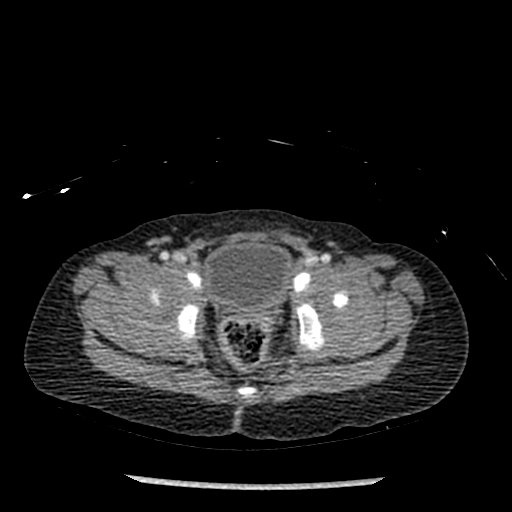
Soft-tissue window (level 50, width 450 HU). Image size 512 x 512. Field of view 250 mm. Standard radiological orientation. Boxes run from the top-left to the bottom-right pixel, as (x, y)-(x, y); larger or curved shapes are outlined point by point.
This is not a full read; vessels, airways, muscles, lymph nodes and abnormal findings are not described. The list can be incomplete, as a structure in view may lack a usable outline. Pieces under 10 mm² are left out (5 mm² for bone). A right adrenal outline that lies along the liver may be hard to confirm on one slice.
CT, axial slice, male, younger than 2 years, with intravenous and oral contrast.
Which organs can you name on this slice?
Head of the right femur, bladder, rectum and head of the left femur.
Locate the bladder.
Outline (250, 242) (278, 246) (289, 254) (291, 271) (282, 296) (273, 305) (252, 311) (235, 311) (215, 305) (205, 288) (206, 258) (224, 245).
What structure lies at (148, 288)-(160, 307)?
Head of the right femur.
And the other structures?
- Rectum: outline (255, 312) (270, 314) (275, 329) (263, 363) (251, 372) (238, 372) (229, 365) (222, 355) (215, 329) (226, 316) (236, 313)
- Head of the left femur: (331, 289)-(348, 307)
- Remaining bones: (178, 305)-(197, 337); (187, 272)-(200, 287); (238, 388)-(254, 395); (294, 272)-(309, 291); (297, 304)-(323, 349)
- Body surface (skin): outline (234, 209) (272, 209) (348, 224) (376, 240) (406, 246) (430, 259) (453, 288) (467, 326) (467, 357) (452, 389) (433, 406) (384, 423) (309, 439) (262, 441) (237, 436) (192, 437) (131, 423) (52, 397) (35, 383) (25, 360) (26, 337) (48, 282) (67, 258) (83, 248) (152, 220) (182, 213)